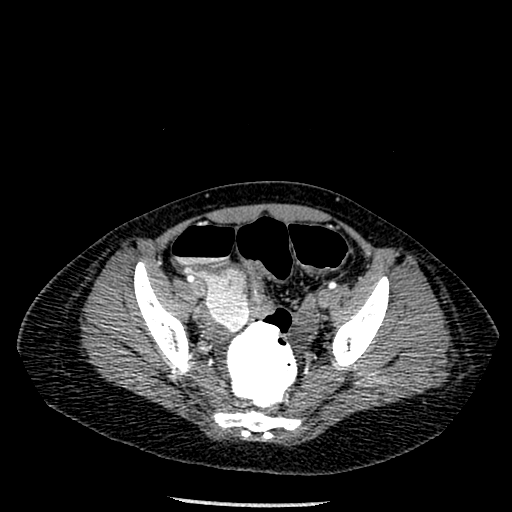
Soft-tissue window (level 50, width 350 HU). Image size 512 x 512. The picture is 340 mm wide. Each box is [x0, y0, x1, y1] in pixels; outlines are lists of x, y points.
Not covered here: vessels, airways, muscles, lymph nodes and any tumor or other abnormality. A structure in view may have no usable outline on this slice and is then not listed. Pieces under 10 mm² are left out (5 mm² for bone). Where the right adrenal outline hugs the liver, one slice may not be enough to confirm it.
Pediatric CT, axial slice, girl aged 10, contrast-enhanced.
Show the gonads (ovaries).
Outline 204,311 210,316 216,326 218,333 218,337 216,340 210,339 202,330 200,324 200,316; outline 309,294 312,295 315,299 318,310 319,322 317,331 312,341 305,349 301,350 298,347 294,338 294,319 300,306; 6.2 cm².
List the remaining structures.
Large intestine: outline 262,215 288,223 332,227 345,237 350,246 344,262 333,271 311,273 296,265 285,282 263,280 268,298 288,309 292,315 288,342 296,364 296,376 285,400 271,411 263,411 236,398 216,359 219,342 243,328 251,316 249,281 241,261 233,254 213,263 176,267 170,256 172,241 191,224 240,225; 65.3 cm²
Small intestine: outline 231,259 240,265 245,275 248,294 248,315 246,321 238,329 227,332 220,327 207,309 206,285 196,272 200,268 225,263; 11.7 cm²
Bones: outline 139,262 145,268 151,288 160,305 178,320 183,327 189,356 186,362 188,367 183,372 177,367 173,371 172,364 157,344 141,313 134,290 134,273; outline 251,412 255,412 270,418 298,420 299,424 290,430 281,426 272,427 267,430 271,434 271,437 265,438 263,431 254,431 242,425 222,427 218,424 214,417 216,414 219,413 246,414; [242, 430, 249, 437]; outline 383,277 388,281 388,299 382,322 362,354 352,363 346,366 340,365 332,347 336,333 364,305
Skin surface: outline 262,180 311,184 353,200 419,242 467,285 488,312 496,330 489,359 465,402 446,426 427,442 384,463 338,475 285,476 229,471 163,459 108,439 63,415 42,396 20,354 18,332 29,306 53,276 99,238 141,214 216,186